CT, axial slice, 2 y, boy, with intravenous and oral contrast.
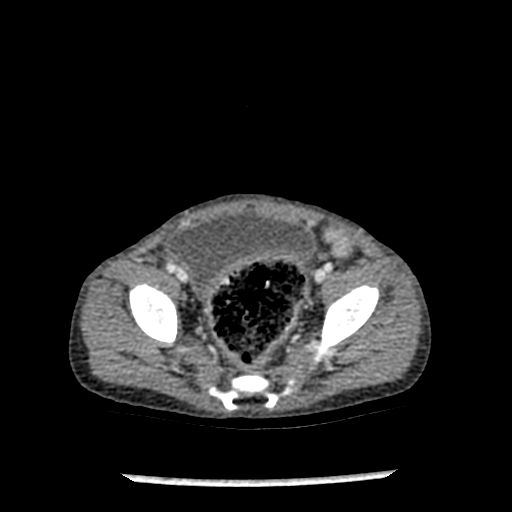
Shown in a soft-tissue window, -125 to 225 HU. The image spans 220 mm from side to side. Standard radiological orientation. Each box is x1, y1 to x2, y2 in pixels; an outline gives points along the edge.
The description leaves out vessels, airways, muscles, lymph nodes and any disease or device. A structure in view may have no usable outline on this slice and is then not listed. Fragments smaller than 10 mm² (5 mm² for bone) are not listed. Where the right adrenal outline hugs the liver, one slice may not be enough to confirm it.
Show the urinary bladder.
Outline [242, 208, 278, 214, 303, 223, 315, 240, 313, 261, 305, 265, 290, 252, 261, 255, 239, 263, 206, 288, 197, 290, 184, 267, 166, 251, 167, 236, 177, 228, 208, 216]; 13.4 cm².
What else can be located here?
Rectum: outline [222, 285, 227, 286, 234, 292, 266, 344, 262, 356, 249, 367, 244, 367, 236, 362, 221, 347, 210, 328, 207, 316, 208, 298, 214, 289]; 5.5 cm²
Large intestine: outline [276, 254, 291, 254, 300, 262, 309, 276, 310, 289, 297, 311, 297, 320, 289, 335, 280, 345, 270, 345, 237, 293, 225, 284, 224, 280, 237, 266]; 9.2 cm²
Small intestine: x1=320 y1=227 x2=353 y2=258; 1.5 cm²
Bones: x1=129 y1=284 x2=177 y2=342; x1=210 y1=388 x2=236 y2=409; x1=233 y1=376 x2=267 y2=391; x1=266 y1=394 x2=277 y2=407; outline [364, 285, 370, 288, 376, 288, 378, 292, 378, 297, 372, 312, 354, 332, 329, 346, 326, 352, 316, 359, 318, 355, 317, 347, 322, 341, 322, 330, 328, 309, 332, 304, 352, 290]
Skin surface: outline [242, 192, 293, 198, 340, 214, 388, 246, 411, 269, 427, 305, 431, 343, 425, 366, 410, 387, 386, 399, 331, 413, 295, 419, 244, 421, 202, 419, 124, 405, 93, 393, 78, 380, 70, 363, 68, 340, 76, 299, 90, 273, 107, 258, 175, 214, 212, 198]